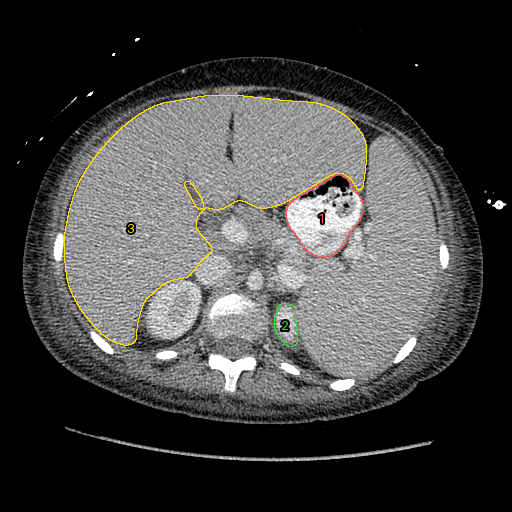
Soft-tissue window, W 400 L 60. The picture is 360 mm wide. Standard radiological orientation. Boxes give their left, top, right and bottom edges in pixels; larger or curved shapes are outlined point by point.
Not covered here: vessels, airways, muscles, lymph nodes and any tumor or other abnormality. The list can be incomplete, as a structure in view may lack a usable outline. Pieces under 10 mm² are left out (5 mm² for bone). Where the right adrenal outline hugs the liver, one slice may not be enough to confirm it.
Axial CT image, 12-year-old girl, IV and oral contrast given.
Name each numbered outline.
1: stomach
2: left kidney
3: liver
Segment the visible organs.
| Structure | Location |
|---|---|
| Spinal canal | outline (230, 333) (241, 335) (245, 338) (247, 342) (246, 352) (243, 355) (234, 359) (225, 357) (218, 348) (218, 343) (220, 339) (224, 335) |
| Liver | outline (204, 95) (316, 102) (341, 112) (356, 125) (365, 140) (363, 186) (358, 190) (347, 176) (335, 173) (276, 206) (261, 208) (238, 200) (220, 209) (206, 207) (197, 217) (196, 228) (212, 251) (187, 277) (168, 281) (145, 300) (133, 343) (116, 343) (93, 326) (68, 286) (64, 232) (74, 191) (99, 150) (136, 115) (163, 102) with a hole (186, 181) (200, 196) (202, 208) (193, 202) (184, 185); about 195.8 cm² on this slice |
| Gallbladder | left=185, top=182, right=202, bottom=208 |
| Spleen | outline (377, 134) (387, 134) (394, 139) (419, 171) (435, 221) (435, 274) (423, 315) (396, 354) (374, 371) (341, 377) (324, 371) (308, 355) (298, 326) (297, 303) (310, 276) (343, 272) (361, 250) (368, 223) (368, 151); about 97.0 cm² on this slice |
| Stomach | outline (337, 174) (343, 175) (351, 183) (362, 200) (363, 212) (339, 250) (326, 257) (313, 255) (304, 248) (288, 226) (286, 209) (293, 199); about 21.6 cm² on this slice |
| Pancreas | outline (238, 204) (249, 206) (284, 228) (308, 255) (315, 258) (335, 258) (342, 264) (342, 269) (340, 271) (320, 274) (309, 273) (302, 270) (290, 255) (275, 241) (267, 240) (259, 244) (253, 244) (248, 238) (249, 231) (247, 225) (235, 212); about 11.1 cm² on this slice |
| Left adrenal gland | outline (274, 275) (277, 275) (279, 277) (285, 290) (267, 290) (267, 284) (270, 278); about 1.1 cm² on this slice |
| Right kidney | outline (180, 279) (195, 283) (201, 290) (201, 304) (197, 317) (189, 330) (181, 337) (173, 340) (156, 339) (146, 330) (145, 315) (148, 303) (158, 290); about 13.2 cm² on this slice |
| Left kidney | outline (281, 303) (291, 304) (295, 308) (297, 342) (293, 346) (287, 346) (284, 344) (274, 329) (274, 316) (276, 313) (277, 306); about 4.2 cm² on this slice |
| Skeleton | outline (59, 234) (61, 234) (63, 237) (63, 244) (61, 258) (56, 260) (53, 251) (56, 238); outline (91, 332) (96, 333) (103, 339) (110, 346) (113, 352) (108, 353) (104, 351) (93, 340); left=156, top=350, right=176, bottom=359; outline (210, 355) (220, 355) (233, 362) (243, 357) (252, 357) (255, 360) (255, 364) (253, 369) (245, 369) (239, 373) (235, 382) (235, 387) (233, 391) (230, 391) (224, 387) (226, 380) (223, 372) (221, 370) (212, 368) (209, 365) (208, 362); outline (230, 294) (242, 296) (246, 301) (251, 302) (253, 305) (251, 307) (246, 306) (243, 310) (243, 313) (226, 313) (224, 315) (215, 315) (212, 318) (210, 318) (210, 311) (217, 300) (221, 297); left=281, top=362, right=299, bottom=374; outline (342, 379) (352, 379) (354, 382) (350, 387) (345, 390) (336, 390) (331, 387) (331, 384) (333, 382); outline (412, 337) (415, 338) (415, 344) (411, 351) (404, 358) (395, 362) (394, 359) (400, 349); left=439, top=245, right=448, bottom=267 |
| Outer skin contour | outline (242, 56) (271, 56) (315, 64) (382, 93) (400, 106) (442, 149) (471, 204) (483, 258) (483, 283) (475, 324) (464, 347) (450, 364) (391, 405) (332, 421) (291, 425) (224, 423) (168, 413) (110, 393) (76, 376) (55, 359) (34, 328) (22, 284) (24, 244) (38, 189) (60, 147) (93, 114) (128, 92) (195, 64) |